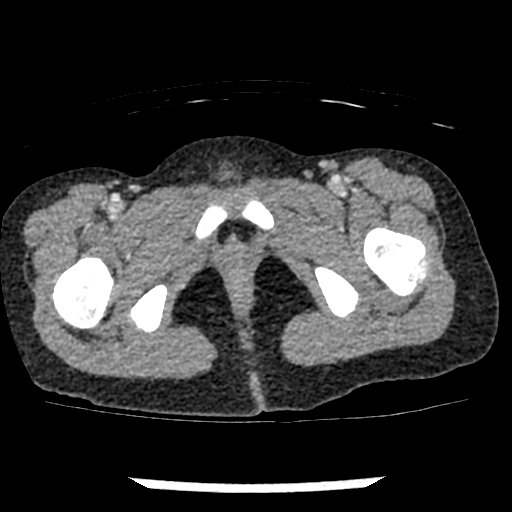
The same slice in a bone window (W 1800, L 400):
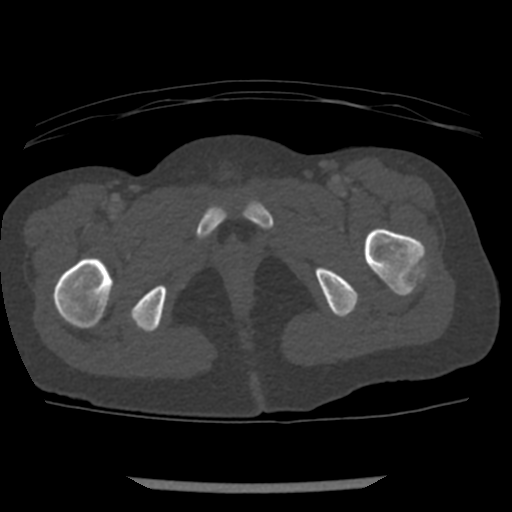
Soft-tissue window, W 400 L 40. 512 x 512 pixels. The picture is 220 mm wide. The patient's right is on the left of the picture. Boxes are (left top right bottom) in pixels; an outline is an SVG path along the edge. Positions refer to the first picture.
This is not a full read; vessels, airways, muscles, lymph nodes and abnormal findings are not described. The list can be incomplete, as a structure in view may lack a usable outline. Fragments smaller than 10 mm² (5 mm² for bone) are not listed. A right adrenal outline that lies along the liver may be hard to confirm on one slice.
Axial CT, female, 5 years old, with intravenous contrast.
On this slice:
Right proximal femur: outline M83 257L99 258L113 277V287L103 315L90 328H81L65 320L57 311L52 297L59 276Z
Rectum: (229 268 246 287)
Left proximal femur: outline M376 227L413 236L422 241L425 246L427 253L426 277L419 287L406 296L395 294L367 266L364 260L366 234Z
Other bones: outline M157 285H163L166 288V298L164 302V308L162 310V316L159 325L155 329L152 331H145L136 325V323L130 315V312L136 303L146 293Z; outline M211 206L221 207L226 213V216L209 234L200 238L196 234V228L206 210Z; outline M253 200L259 202L270 213L273 218V225L270 228H263L242 214L246 206Z; outline M318 267H324L335 272L341 276L357 293V302L354 308L346 315H336L329 308L315 275V270Z
Skin surface: outline M217 136L256 137L308 154L357 147L394 149L417 155L439 168L467 206L497 287V327L485 353L467 365L434 377L375 383L313 409L246 417L166 415L113 409L58 395L38 384L22 358L1 303L4 299L0 271L1 215L26 188L48 176L85 167L143 172L191 142Z